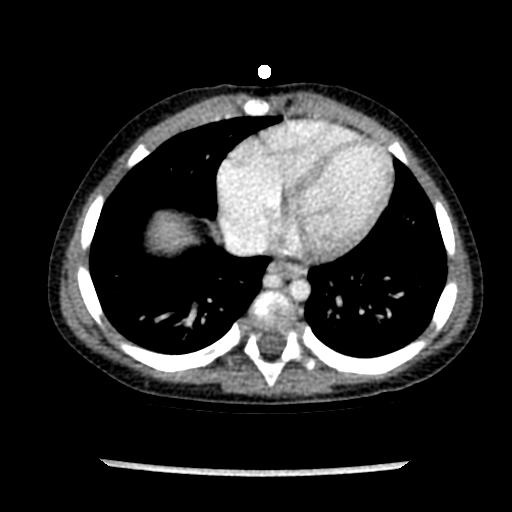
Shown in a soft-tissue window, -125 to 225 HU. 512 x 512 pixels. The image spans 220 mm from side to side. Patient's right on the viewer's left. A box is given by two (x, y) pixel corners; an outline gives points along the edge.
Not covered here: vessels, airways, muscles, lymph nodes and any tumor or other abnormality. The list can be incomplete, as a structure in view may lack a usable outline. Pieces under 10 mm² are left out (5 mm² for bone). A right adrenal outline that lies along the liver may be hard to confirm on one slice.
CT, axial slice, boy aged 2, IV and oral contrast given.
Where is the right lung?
Outline (266, 116) (276, 121) (243, 137) (219, 162) (215, 171) (213, 212) (210, 214) (186, 203) (161, 203) (147, 212) (139, 226) (135, 248) (140, 259) (155, 265) (178, 263) (211, 246) (232, 258) (266, 258) (258, 289) (241, 313) (215, 339) (201, 337) (196, 331) (195, 324) (204, 326) (210, 314) (207, 309) (200, 309) (198, 299) (193, 299) (186, 307) (186, 313) (170, 326) (182, 332) (179, 339) (182, 344) (177, 349) (131, 339) (107, 315) (92, 278) (92, 243) (108, 199) (134, 167) (175, 136) (234, 118) with a hole (182, 304) (186, 307) (181, 312) (155, 326) (150, 320) (134, 320) (142, 312) (156, 315) (167, 309) (180, 309); (186, 333)-(193, 342).
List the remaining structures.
Liver: (151, 213)-(191, 250)
Heart: outline (296, 120) (327, 122) (378, 144) (389, 155) (392, 165) (392, 182) (387, 197) (365, 234) (332, 259) (308, 261) (275, 251) (233, 253) (226, 243) (220, 222) (219, 170) (227, 157) (251, 137) (277, 124)
Spinal canal: (259, 327)-(284, 356)
Esophagus: (276, 262)-(307, 279)
Left lung: outline (396, 161) (409, 171) (431, 206) (445, 254) (445, 279) (431, 316) (412, 339) (385, 353) (351, 353) (330, 346) (314, 332) (306, 317) (306, 305) (312, 294) (308, 275) (313, 268) (327, 266) (349, 254) (372, 231) (390, 204) (396, 185) with a hole (401, 289) (406, 290) (406, 295) (399, 300) (389, 300) (384, 296) (388, 291) with a hole (336, 293) (342, 294) (344, 308) (342, 319) (335, 322) (325, 318) (325, 310) with a hole (370, 299) (375, 311) (382, 312) (387, 304) (394, 316) (389, 321) (383, 320) (380, 326) (368, 313) (359, 316) (357, 305) (365, 305)
Bones: outline (80, 268) (83, 268) (88, 273) (93, 285) (101, 311) (98, 315) (99, 322) (89, 312) (82, 297) (78, 283) (78, 272); outline (98, 197) (101, 197) (102, 199) (101, 208) (91, 239) (89, 243) (84, 247) (81, 242) (82, 227) (90, 206); outline (234, 324) (237, 325) (239, 330) (239, 338) (235, 344) (208, 363) (184, 370) (164, 371) (156, 369) (136, 359) (127, 353) (122, 347) (123, 345) (128, 345) (163, 355) (189, 354) (215, 343) (222, 338); (128, 145)-(148, 165); (244, 101)-(267, 114); outline (291, 332) (293, 332) (296, 335) (295, 337) (299, 350) (298, 356) (290, 358) (283, 362) (273, 383) (270, 385) (254, 360) (245, 351) (245, 348) (249, 339) (252, 336) (254, 336) (255, 344) (258, 350) (257, 357) (265, 363) (281, 363) (283, 361) (282, 354) (287, 345) (288, 336); (255, 292)-(287, 315); outline (306, 327) (308, 327) (312, 334) (326, 347) (338, 354) (351, 358) (377, 358) (396, 352) (417, 342) (423, 342) (423, 345) (409, 359) (386, 372) (379, 374) (346, 372) (328, 365) (306, 345) (303, 338); (307, 361)-(313, 368); (389, 142)-(406, 161); outline (452, 283) (456, 287) (455, 300) (447, 319) (438, 328) (437, 324) (434, 321) (434, 313) (444, 289) (449, 284); (436, 202)-(454, 253)
Skin surface: outline (260, 80) (331, 84) (377, 101) (413, 130) (449, 181) (477, 247) (483, 297) (479, 320) (471, 338) (445, 367) (431, 377) (395, 392) (334, 403) (236, 406) (182, 401) (147, 395) (123, 385) (82, 357) (56, 327) (47, 296) (52, 246) (72, 196) (109, 140) (141, 111) (178, 92)